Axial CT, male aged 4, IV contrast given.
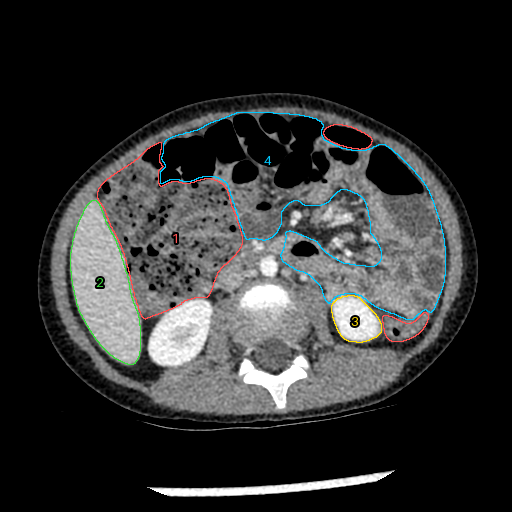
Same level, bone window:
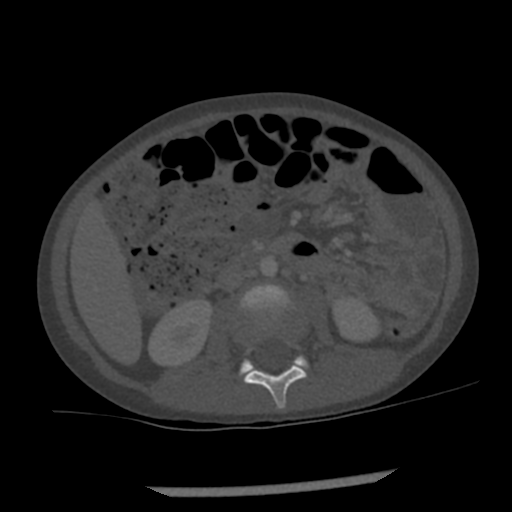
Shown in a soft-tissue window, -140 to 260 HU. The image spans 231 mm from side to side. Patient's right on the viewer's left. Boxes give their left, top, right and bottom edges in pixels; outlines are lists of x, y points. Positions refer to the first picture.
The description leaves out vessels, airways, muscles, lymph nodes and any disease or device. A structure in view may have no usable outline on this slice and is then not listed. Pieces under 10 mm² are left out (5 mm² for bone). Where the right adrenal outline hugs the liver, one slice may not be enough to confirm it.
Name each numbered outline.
1: large intestine
2: liver
3: left kidney
4: small intestine
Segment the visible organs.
- Liver: outline (91, 200) (99, 203) (116, 240) (138, 313) (140, 351) (133, 364) (114, 358) (99, 344) (76, 304) (70, 252) (78, 221)
- Large intestine: outline (158, 142) (161, 142) (159, 161) (163, 166) (158, 171) (159, 184) (171, 181) (189, 183) (204, 178) (222, 183) (241, 231) (242, 244) (217, 273) (207, 297) (185, 300) (145, 319) (134, 297) (124, 254) (97, 198) (97, 191) (107, 178); left=323, top=124, right=372, bottom=149; left=382, top=312, right=428, bottom=341
- Right kidney: outline (195, 299) (206, 300) (212, 310) (202, 348) (192, 359) (181, 365) (166, 367) (156, 364) (148, 351) (148, 342) (153, 329) (168, 312)
- Small intestine: outline (236, 112) (289, 113) (316, 118) (323, 124) (321, 134) (325, 140) (352, 150) (385, 144) (415, 171) (429, 190) (445, 246) (444, 282) (431, 312) (425, 309) (413, 319) (405, 319) (354, 293) (338, 295) (328, 303) (320, 286) (308, 274) (282, 261) (280, 254) (285, 232) (290, 230) (317, 241) (327, 253) (344, 263) (375, 265) (381, 258) (381, 251) (370, 233) (366, 204) (356, 193) (341, 189) (321, 205) (304, 205) (294, 200) (281, 212) (277, 232) (262, 240) (245, 238) (228, 186) (221, 179) (203, 176) (191, 181) (170, 179) (160, 183) (160, 171) (165, 166) (161, 156) (166, 139)
- Duodenum: outline (280, 234) (283, 236) (283, 240) (281, 248) (277, 253) (267, 252) (255, 264) (250, 266) (246, 266) (243, 263) (241, 259) (241, 252) (246, 245) (254, 250) (262, 250) (270, 240)
- Left kidney: left=331, top=295, right=381, bottom=342
- Bones: outline (298, 356) (302, 356) (307, 363) (307, 367) (304, 369) (306, 376) (294, 381) (288, 386) (285, 393) (285, 405) (282, 408) (277, 406) (272, 395) (265, 387) (258, 384) (246, 383) (243, 380) (245, 375) (240, 375) (239, 373) (241, 365) (246, 359) (255, 369) (277, 376) (288, 369); left=240, top=284, right=289, bottom=312
- Skin surface: outline (273, 93) (311, 96) (349, 108) (411, 141) (442, 170) (465, 207) (475, 239) (477, 281) (468, 313) (450, 343) (419, 376) (394, 395) (360, 409) (324, 417) (257, 423) (176, 421) (131, 411) (78, 377) (57, 352) (47, 333) (40, 311) (37, 279) (40, 251) (52, 215) (66, 192) (90, 166) (153, 120) (205, 100)